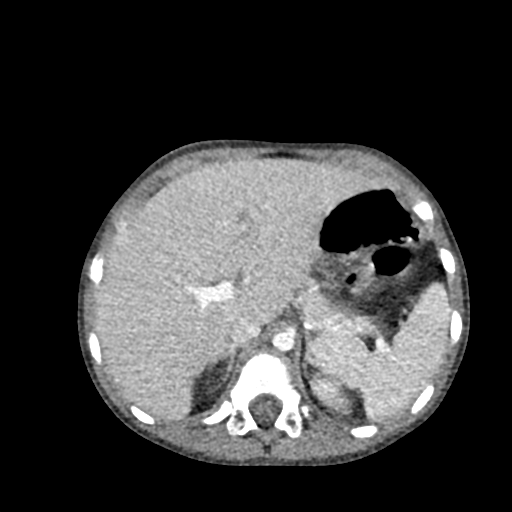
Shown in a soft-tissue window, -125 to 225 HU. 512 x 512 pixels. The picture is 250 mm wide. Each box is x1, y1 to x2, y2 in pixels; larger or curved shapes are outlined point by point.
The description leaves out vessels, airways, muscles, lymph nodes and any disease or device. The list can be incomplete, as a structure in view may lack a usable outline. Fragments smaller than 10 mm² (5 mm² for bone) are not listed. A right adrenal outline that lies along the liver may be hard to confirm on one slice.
Transverse CT slice, girl, 5 years old, with contrast.
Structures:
- Liver: outline [262, 159, 330, 165, 362, 174, 379, 184, 350, 192, 329, 207, 317, 226, 309, 267, 295, 291, 268, 322, 242, 319, 231, 325, 225, 345, 197, 376, 192, 402, 186, 413, 166, 416, 150, 411, 121, 393, 110, 374, 102, 349, 98, 302, 111, 252, 144, 204, 172, 182, 210, 166]
- Right adrenal: outline [233, 345, 235, 348, 234, 359, 232, 368, 227, 378, 219, 387, 212, 392, 206, 394, 205, 391, 207, 388, 217, 385, 224, 376, 230, 361, 230, 357, 227, 356, 220, 360, 207, 373, 208, 364, 214, 357, 225, 352]
- Vertebral canal: x1=250 y1=396 x2=279 y2=423
- Pancreas: outline [308, 292, 316, 292, 324, 295, 336, 308, 357, 320, 363, 326, 364, 332, 357, 334, 339, 329, 321, 330, 311, 324, 306, 319, 302, 308, 302, 296]
- Left adrenal: x1=302 y1=343 x2=317 y2=378
- Left kidney: x1=310 y1=372 x2=351 y2=415
- Spleen: outline [431, 283, 440, 283, 448, 300, 447, 335, 439, 361, 405, 406, 384, 419, 370, 421, 361, 392, 322, 369, 312, 352, 311, 341, 325, 332, 343, 332, 358, 337, 373, 354, 388, 352, 393, 337, 404, 326]
- Stomach: outline [373, 187, 386, 187, 397, 194, 421, 225, 421, 242, 416, 245, 381, 245, 358, 262, 328, 271, 320, 270, 315, 264, 315, 249, 318, 231, 326, 214, 345, 197]
- Large bowel: x1=342 y1=246 x2=415 y2=297
- Bone: x1=89 y1=334 x2=100 y2=362; x1=90 y1=258 x2=102 y2=283; x1=131 y1=406 x2=153 y2=423; outline [260, 354, 277, 358, 284, 365, 288, 384, 299, 396, 297, 409, 301, 429, 296, 437, 276, 427, 275, 422, 281, 413, 283, 402, 271, 392, 258, 393, 248, 402, 248, 411, 256, 425, 255, 429, 250, 429, 243, 434, 231, 433, 227, 429, 231, 413, 215, 423, 204, 421, 225, 401, 230, 403, 232, 401, 230, 394, 240, 378, 242, 369, 253, 357]; x1=351 y1=426 x2=376 y2=437; x1=412 y1=385 x2=433 y2=412; x1=414 y1=202 x2=432 y2=219; x1=440 y1=249 x2=454 y2=273; x1=450 y1=311 x2=461 y2=341
- Body surface (skin): outline [211, 139, 349, 142, 370, 146, 389, 154, 410, 169, 437, 200, 457, 242, 466, 271, 469, 331, 463, 357, 444, 398, 421, 425, 401, 439, 361, 459, 333, 465, 208, 463, 170, 451, 137, 434, 111, 411, 97, 391, 82, 356, 77, 323, 78, 283, 88, 246, 111, 205, 145, 168, 176, 148]